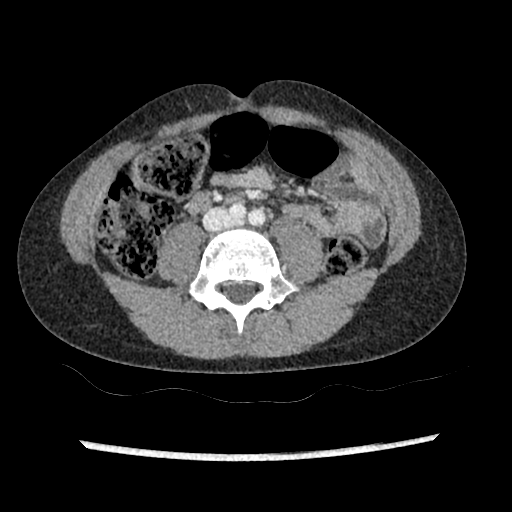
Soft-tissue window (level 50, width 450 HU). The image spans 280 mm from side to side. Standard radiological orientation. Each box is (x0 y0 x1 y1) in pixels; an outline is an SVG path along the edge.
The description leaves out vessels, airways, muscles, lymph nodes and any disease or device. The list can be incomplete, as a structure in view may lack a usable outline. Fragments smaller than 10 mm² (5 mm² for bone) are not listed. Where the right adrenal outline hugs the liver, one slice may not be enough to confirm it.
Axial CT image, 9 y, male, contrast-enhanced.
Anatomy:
[{"structure": "small intestine", "location": ["(184 190 212 216)", "outline M259 163L267 169L276 188L274 190H266L247 187L245 189V202L243 204L234 201L222 203L227 189L225 187L212 186L208 183L211 174L214 172L222 174L241 173Z", "outline M344 150L354 153L368 167L385 204L387 232L382 243L374 250H369L350 233L320 237L303 221L284 213L280 208L288 202L331 204V198L313 188L310 181L335 162Z"], "area": "23.1 cm²"},
{"structure": "large intestine", "location": ["outline M244 109L257 112L275 124L326 132L339 142V156L308 179L280 169L265 150L237 171L221 172L205 167L196 192L177 205L179 221L160 238L156 272L145 280L132 279L119 272L102 254L95 238L96 211L115 175L130 159L152 144L191 132L206 135L212 120Z", "(321 235 368 279)"], "area": "54.2 cm²"},
{"structure": "bones", "location": ["outline M236 229H249L263 236L273 248L283 278L296 288L269 309H251L244 318L241 332L227 309L217 307L211 310L189 291L208 244L218 234Z with a hole M228 279H250L261 283L264 288L247 303L236 305L214 289L218 282Z"]},
{"structure": "skin surface", "location": ["outline M274 80L305 82L344 99L401 142L440 181L455 207L465 241V270L461 287L440 323L412 345L378 359L262 373H187L127 365L81 351L50 332L26 301L17 264L24 221L45 185L121 120L170 90L192 84H212L235 93H245Z"]}]